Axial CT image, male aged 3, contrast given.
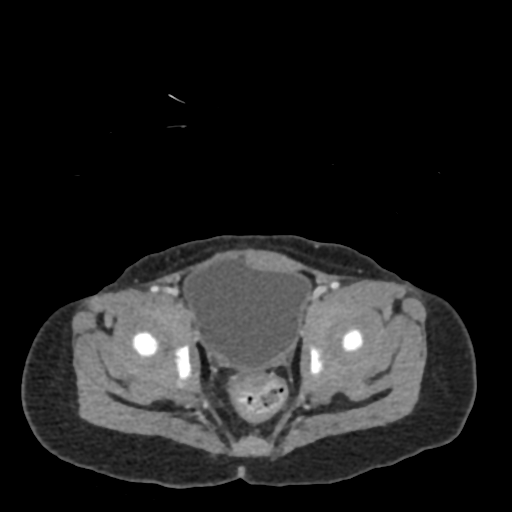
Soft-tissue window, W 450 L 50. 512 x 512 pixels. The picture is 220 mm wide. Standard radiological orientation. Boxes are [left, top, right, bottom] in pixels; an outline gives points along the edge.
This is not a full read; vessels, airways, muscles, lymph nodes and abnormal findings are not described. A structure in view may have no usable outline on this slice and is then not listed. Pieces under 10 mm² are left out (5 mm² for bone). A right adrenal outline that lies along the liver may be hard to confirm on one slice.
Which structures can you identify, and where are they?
Right femoral head: [132, 331, 158, 357]
Urinary bladder: outline 231,256 242,258 250,266 296,272 311,282 297,341 285,357 267,367 241,369 215,357 200,339 190,313 184,294 186,276 212,260
Rectum: outline 240,371 268,371 280,376 284,380 287,387 287,397 281,407 266,420 261,422 247,421 234,408 226,390 226,381 231,375
Left femoral head: [341, 328, 364, 352]
Other bones: [176, 346, 190, 378]; [311, 348, 321, 373]
Outer skin contour: outline 232,234 293,235 346,246 446,301 468,331 476,362 475,396 459,432 440,446 344,480 291,486 235,482 180,489 134,483 77,467 45,448 26,419 21,383 30,346 48,317 62,306 102,288 150,254 193,240